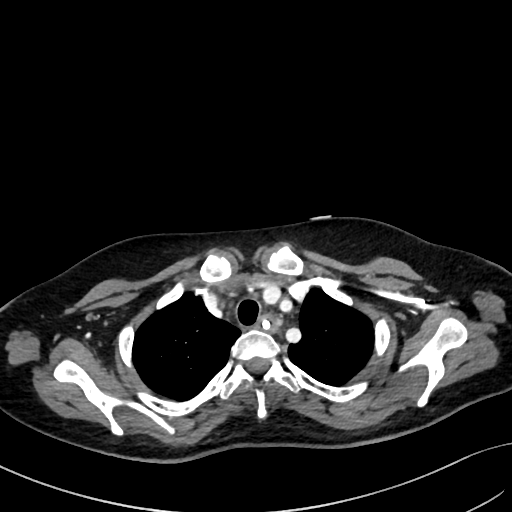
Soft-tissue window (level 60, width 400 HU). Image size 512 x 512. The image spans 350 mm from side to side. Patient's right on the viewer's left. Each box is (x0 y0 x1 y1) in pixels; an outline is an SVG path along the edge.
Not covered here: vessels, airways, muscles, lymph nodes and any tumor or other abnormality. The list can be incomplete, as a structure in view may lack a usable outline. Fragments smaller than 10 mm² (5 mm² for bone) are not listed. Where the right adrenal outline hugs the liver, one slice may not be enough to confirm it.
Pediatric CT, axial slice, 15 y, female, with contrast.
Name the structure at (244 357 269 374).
Spinal canal.
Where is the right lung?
Outline M186 292L199 296L212 315L232 323L237 321L238 307L244 300H253L258 312L253 323L240 327L241 332L231 346L224 366L196 395L180 401L157 394L142 381L132 361V346L138 327L153 312L176 301Z.
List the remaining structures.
- Left lung: outline M312 288H318L333 299L359 310L370 319L373 326L374 343L369 360L342 385H329L315 379L294 364L287 353L289 345L301 337L298 313Z
- Esophagus: (256 313 276 334)
- Skeleton: outline M65 360H69L79 366L102 393L122 402L113 406L111 409L113 419L122 430L121 434H117L112 431L108 418L86 397L83 390L76 383L61 382L56 379L54 376V371L56 367Z; (119 327 133 366); outline M128 402H135L153 412L171 427L173 429V432H169L148 415L128 405Z; outline M228 363L231 365L223 380L225 382L231 376L238 364L252 379L250 381L244 378L242 379L226 398H222L218 393L182 415L170 416L157 412L145 404L138 395L140 392H143L164 401L175 403L187 402L197 396Z; outline M179 283L181 284L183 289L181 295L173 301L159 308L156 307L158 301Z; (200 255 231 282); outline M252 330L262 332L272 338L279 348L272 357L279 362L285 372L293 377L295 376L287 366L285 359L316 381L327 386L347 388L365 383L364 390L346 401H335L304 387L297 391L291 390L273 377L265 380L264 376L272 365L270 357L253 356L249 359H240L233 355L232 348L237 340L243 334Z; (256 391 265 417); (268 246 303 275); outline M323 285L335 288L348 296L352 301L351 304L340 301L325 292L322 288Z; (375 319 389 355); outline M448 318H453L462 324L466 329L467 336L461 345L450 348L443 354L442 363L444 366V373L430 391L426 402L419 406L417 402L428 384V368L425 364L411 365L402 370H400V368L419 353L433 337L442 321Z
- Outer skin contour: outline M318 216H351L384 222L429 242L475 254L510 270L511 390L478 401L418 431L377 443L339 449L242 447L177 463L132 461L89 451L36 431L0 410L2 304L94 252L128 238L172 232L265 228Z